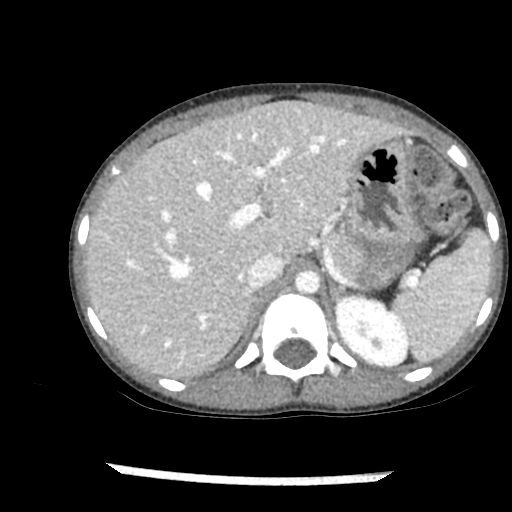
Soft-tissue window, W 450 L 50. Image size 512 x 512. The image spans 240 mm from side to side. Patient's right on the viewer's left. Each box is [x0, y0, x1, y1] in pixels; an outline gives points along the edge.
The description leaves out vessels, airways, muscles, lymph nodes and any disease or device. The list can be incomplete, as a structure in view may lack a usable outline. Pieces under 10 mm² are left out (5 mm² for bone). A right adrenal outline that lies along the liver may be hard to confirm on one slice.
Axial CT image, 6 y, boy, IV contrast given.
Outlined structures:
[{"structure": "liver", "location": ["outline 286,100 314,102 365,114 408,128 411,132 381,140 359,156 331,216 309,239 302,254 290,262 274,254 265,255 246,269 245,278 251,290 247,321 237,340 212,368 192,377 174,378 137,367 124,357 109,336 94,309 86,283 86,240 106,189 146,149 184,128 245,108"]},
{"structure": "spinal canal", "location": ["[276, 338, 314, 369]"]},
{"structure": "pancreas", "location": ["[327, 230, 368, 281]"]},
{"structure": "left kidney", "location": ["outline 346,296 362,296 378,300 396,314 407,337 407,352 400,363 393,366 374,365 360,359 346,347 335,320 336,300"]},
{"structure": "stomach", "location": ["outline 393,138 400,138 403,142 408,168 408,199 426,237 415,246 411,262 398,276 383,287 373,288 361,280 370,248 345,224 346,185 362,154 373,145"]},
{"structure": "spleen", "location": ["outline 473,228 483,231 491,245 489,285 477,315 461,338 440,357 421,362 411,351 406,328 392,303 401,290 415,290 431,262 439,255 447,255 460,248"]},
{"structure": "large intestine", "location": ["outline 418,143 431,147 442,156 457,174 455,181 457,187 466,188 471,194 471,209 451,234 441,235 427,230 413,210 409,189 408,150"]},
{"structure": "bones", "location": ["[78, 218, 89, 242]", "[88, 310, 105, 336]", "[160, 379, 183, 391]", "outline 283,294 297,294 312,300 321,310 330,331 328,343 337,343 355,364 350,366 331,356 330,360 338,369 336,373 326,367 319,373 297,379 269,373 261,354 245,365 237,366 236,362 251,343 261,346 259,331 264,315 272,302 with a hole 289,337 303,338 316,350 315,357 301,368 288,368 273,356 277,346", "[406, 368, 430, 381]", "[448, 146, 466, 166]", "[477, 299, 491, 324]", "[487, 214, 497, 239]"]},
{"structure": "skin surface", "location": ["outline 272,82 346,84 397,96 423,110 460,138 477,158 495,192 510,231 510,286 489,335 472,359 448,381 417,399 381,413 357,416 301,411 257,418 201,415 154,400 128,385 100,357 84,330 71,292 68,250 76,210 102,163 144,123 176,104 222,88"]}]